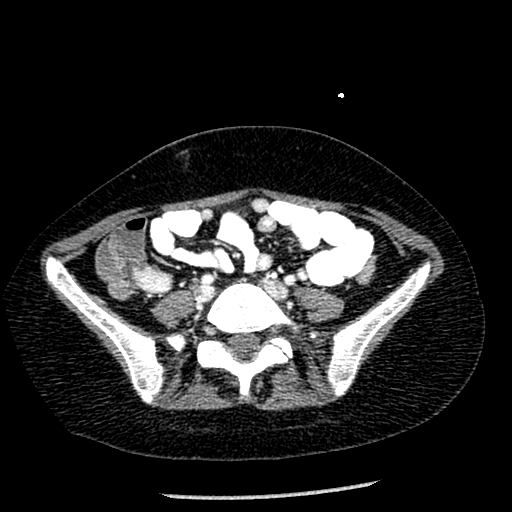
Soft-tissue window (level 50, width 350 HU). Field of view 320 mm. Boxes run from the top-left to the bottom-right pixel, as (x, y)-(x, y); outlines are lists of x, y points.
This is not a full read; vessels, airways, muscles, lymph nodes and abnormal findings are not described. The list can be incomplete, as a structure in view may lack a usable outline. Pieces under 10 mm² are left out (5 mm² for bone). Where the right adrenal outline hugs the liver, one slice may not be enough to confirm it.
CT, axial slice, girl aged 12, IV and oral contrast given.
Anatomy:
The large intestine is at outline (137, 216) (147, 218) (144, 235) (147, 258) (138, 266) (136, 271) (132, 272) (135, 288) (131, 295) (124, 300) (117, 300) (109, 294) (106, 283) (98, 277) (94, 257) (98, 245) (106, 235) (120, 224); outline (372, 254) (374, 254) (376, 257) (375, 271) (371, 279) (367, 283) (360, 284) (356, 282) (355, 278). The small intestine is at (133, 263)-(173, 293); outline (203, 208) (212, 208) (213, 216) (203, 223) (192, 237) (185, 238) (174, 233) (172, 235) (173, 239) (180, 248) (194, 253) (213, 248) (224, 248) (233, 261) (234, 272) (223, 273) (218, 267) (193, 266) (158, 252) (152, 245) (149, 225) (155, 216) (171, 210) (192, 209) (199, 211); outline (227, 211) (232, 211) (245, 217) (253, 229) (253, 242) (256, 247) (262, 252) (270, 250) (273, 253) (275, 261) (271, 267) (262, 271) (244, 272) (242, 252) (235, 245) (216, 238) (222, 214); outline (256, 197) (265, 197) (270, 202) (282, 200) (319, 212) (326, 210) (341, 214) (373, 234) (371, 253) (360, 269) (343, 283) (322, 285) (304, 281) (296, 276) (296, 269) (312, 254) (333, 246) (322, 238) (316, 247) (304, 249) (295, 233) (280, 222) (275, 223) (274, 231) (259, 231) (257, 224) (265, 213) (253, 210) (251, 203). Bones: outline (49, 258) (59, 262) (76, 285) (98, 307) (134, 332) (153, 341) (154, 355) (162, 371) (161, 383) (158, 390) (151, 395) (150, 401) (146, 401) (134, 385) (129, 366) (110, 337) (48, 278) (46, 264); (168, 336)-(183, 350); outline (277, 337) (289, 343) (292, 354) (291, 357) (288, 357) (284, 362) (276, 362) (268, 365) (254, 374) (250, 380) (247, 394) (241, 393) (240, 382) (235, 374) (223, 367) (204, 367) (198, 361) (198, 345) (203, 341) (210, 340) (219, 342) (233, 359) (241, 364) (245, 364) (252, 362) (258, 356) (262, 348) (270, 344) (270, 340); outline (240, 283) (251, 284) (260, 288) (272, 299) (290, 322) (273, 323) (263, 329) (254, 331) (230, 332) (220, 329) (209, 321) (208, 313) (220, 294) (230, 286); outline (426, 264) (429, 265) (429, 269) (422, 285) (402, 308) (378, 328) (363, 349) (348, 386) (342, 393) (337, 394) (328, 373) (334, 354) (334, 337) (384, 302). Skin surface at outline (230, 126) (297, 127) (341, 140) (396, 174) (453, 229) (475, 273) (485, 315) (485, 335) (481, 355) (471, 377) (437, 416) (405, 433) (354, 449) (291, 459) (208, 462) (154, 459) (113, 449) (71, 431) (46, 401) (22, 359) (3, 297) (4, 289) (25, 251) (62, 213) (147, 154) (190, 134).